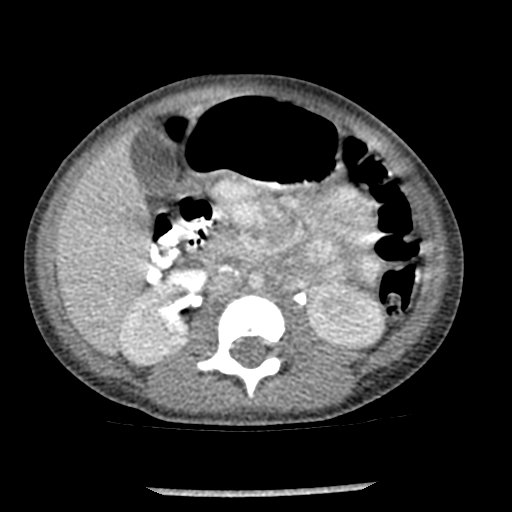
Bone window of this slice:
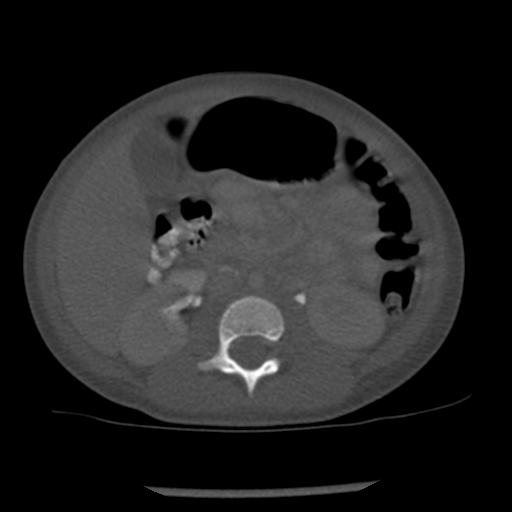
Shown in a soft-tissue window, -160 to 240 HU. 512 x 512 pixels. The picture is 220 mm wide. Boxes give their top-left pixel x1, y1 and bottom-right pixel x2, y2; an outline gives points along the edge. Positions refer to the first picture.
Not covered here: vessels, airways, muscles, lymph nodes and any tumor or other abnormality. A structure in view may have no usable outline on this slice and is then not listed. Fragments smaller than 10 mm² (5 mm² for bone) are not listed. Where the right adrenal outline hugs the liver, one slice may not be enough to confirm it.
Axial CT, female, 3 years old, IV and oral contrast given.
Structures:
Spinal canal at x1=233 y1=336 x2=268 y2=366. The liver is at outline [137, 127, 129, 142, 128, 160, 148, 215, 147, 267, 141, 286, 127, 303, 119, 321, 116, 352, 109, 355, 84, 337, 66, 311, 58, 283, 57, 239, 64, 209, 88, 168, 117, 138]; about 25.6 cm² on this slice. Gallbladder: x1=130 y1=129 x2=176 y2=195; about 4.4 cm² on this slice. Stomach: outline [252, 91, 293, 98, 323, 112, 340, 125, 339, 169, 333, 181, 314, 189, 270, 190, 228, 171, 199, 178, 182, 169, 181, 147, 196, 116, 226, 96]; about 23.3 cm² on this slice. Duodenum: outline [223, 263, 232, 264, 241, 268, 245, 273, 244, 277, 235, 278, 224, 273, 219, 273, 212, 276, 195, 293, 191, 293, 184, 286, 178, 283, 167, 281, 165, 278, 170, 270, 175, 267, 206, 267]; about 2.3 cm² on this slice. The small intestine is at outline [222, 176, 232, 176, 277, 193, 306, 193, 345, 184, 366, 196, 375, 214, 371, 252, 379, 263, 373, 288, 349, 281, 322, 281, 305, 289, 288, 290, 278, 285, 251, 257, 227, 255, 211, 262, 198, 260, 198, 254, 216, 233, 222, 215, 217, 201, 206, 191, 206, 182]; about 26.8 cm² on this slice. The large intestine is at outline [183, 177, 195, 178, 203, 185, 204, 195, 211, 198, 217, 207, 217, 224, 200, 250, 190, 254, 184, 248, 160, 282, 155, 285, 149, 284, 145, 279, 150, 262, 152, 216, 159, 206, 173, 198, 175, 184]; x1=162 y1=113 x2=190 y2=143; outline [345, 131, 360, 137, 380, 156, 403, 186, 417, 219, 422, 244, 421, 275, 409, 312, 397, 323, 389, 319, 376, 291, 380, 261, 373, 250, 377, 232, 375, 200, 368, 193, 353, 188, 342, 174]; about 23.4 cm² on this slice. Right kidney: outline [165, 285, 174, 285, 183, 291, 166, 305, 163, 311, 186, 322, 189, 329, 188, 341, 180, 350, 161, 361, 144, 366, 134, 365, 119, 345, 122, 321, 131, 302, 142, 291, 151, 286]; about 7.5 cm² on this slice. Left kidney: outline [328, 284, 357, 286, 373, 298, 381, 308, 385, 319, 383, 334, 377, 341, 364, 348, 346, 349, 332, 344, 314, 329, 307, 312, 308, 296, 313, 286]; about 7.6 cm² on this slice. Skeleton: outline [250, 295, 265, 298, 271, 302, 284, 323, 284, 330, 275, 342, 269, 342, 260, 335, 243, 335, 236, 338, 228, 349, 229, 355, 248, 369, 258, 367, 268, 358, 274, 357, 279, 360, 277, 371, 261, 377, 251, 395, 248, 393, 246, 383, 239, 375, 224, 373, 216, 368, 204, 370, 198, 367, 199, 362, 210, 359, 218, 351, 219, 321, 228, 305, 234, 300]. Outer skin contour at outline [216, 73, 258, 73, 296, 78, 351, 100, 383, 122, 414, 151, 437, 181, 454, 214, 462, 243, 463, 279, 459, 304, 446, 336, 432, 356, 408, 379, 345, 415, 316, 422, 267, 426, 192, 425, 163, 421, 112, 401, 83, 383, 54, 355, 35, 322, 24, 278, 25, 240, 34, 209, 62, 161, 97, 125, 136, 98, 179, 80].